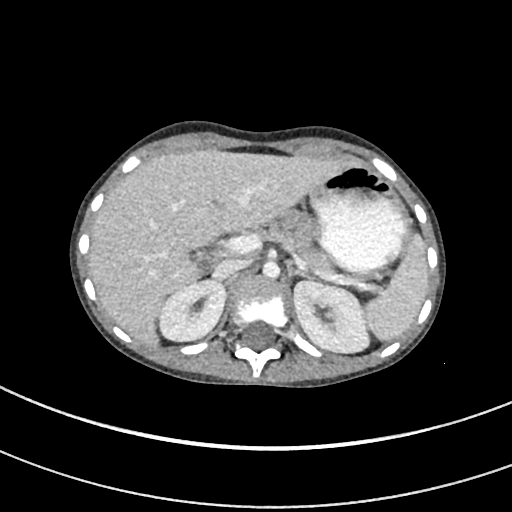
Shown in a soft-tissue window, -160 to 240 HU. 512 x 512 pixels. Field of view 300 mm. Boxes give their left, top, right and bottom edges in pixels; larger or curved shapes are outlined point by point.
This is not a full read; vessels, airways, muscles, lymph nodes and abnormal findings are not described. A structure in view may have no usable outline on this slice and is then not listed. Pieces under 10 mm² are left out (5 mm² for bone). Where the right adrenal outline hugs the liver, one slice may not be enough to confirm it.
Axial CT, 9-year-old female, contrast given.
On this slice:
Liver: outline (194, 151) (355, 163) (316, 181) (304, 195) (266, 223) (229, 233) (191, 251) (189, 257) (198, 278) (180, 285) (160, 303) (154, 321) (158, 344) (152, 346) (138, 341) (120, 327) (100, 301) (90, 265) (91, 230) (100, 208) (123, 177) (157, 156); about 80.7 cm² on this slice
Right kidney: outline (202, 280) (216, 280) (223, 285) (225, 291) (225, 303) (216, 324) (208, 333) (194, 340) (173, 341) (166, 338) (160, 329) (160, 308) (172, 294) (185, 286); about 10.8 cm² on this slice
Gallbladder: left=196, top=257, right=212, bottom=275
Spinal canal: left=241, top=321, right=275, bottom=350
Pancreas: outline (271, 224) (277, 224) (289, 234) (295, 246) (296, 252) (300, 256) (307, 256) (315, 251) (321, 253) (332, 266) (333, 272) (331, 274) (314, 273) (299, 256) (294, 253) (290, 253) (271, 240) (267, 235) (267, 228); about 3.5 cm² on this slice
Small intestine: left=280, top=210, right=316, bottom=254; about 3.6 cm² on this slice
Left adrenal gland: outline (283, 258) (289, 259) (295, 268) (300, 272) (317, 277) (319, 279) (315, 280) (297, 274) (289, 275)
Left kidney: outline (303, 280) (342, 288) (357, 299) (369, 339) (368, 345) (363, 350) (353, 353) (330, 351) (316, 345) (309, 338) (298, 320) (294, 305) (294, 287); about 14.1 cm² on this slice
Stomach: outline (361, 165) (374, 170) (391, 186) (409, 212) (411, 226) (407, 243) (392, 264) (373, 271) (347, 271) (339, 268) (321, 247) (316, 237) (316, 218) (308, 193) (320, 181); about 28.3 cm² on this slice
Spleen: outline (416, 232) (420, 234) (424, 242) (427, 256) (428, 283) (425, 298) (417, 316) (402, 333) (391, 339) (380, 341) (367, 322) (365, 306) (389, 284); about 13.1 cm² on this slice
Skeleton: left=79, top=235, right=88, bottom=253; left=84, top=280, right=95, bottom=299; left=91, top=194, right=103, bottom=210; left=114, top=327, right=130, bottom=341; left=122, top=156, right=139, bottom=171; left=182, top=343, right=206, bottom=354; outline (237, 346) (241, 348) (249, 348) (258, 354) (264, 350) (273, 348) (279, 352) (279, 356) (276, 358) (268, 359) (263, 365) (259, 374) (257, 376) (254, 376) (254, 371) (249, 361) (245, 358) (240, 358) (236, 356) (235, 353); left=239, top=297, right=286, bottom=326; left=294, top=335, right=320, bottom=356; left=374, top=159, right=395, bottom=179; left=381, top=343, right=399, bottom=356; left=415, top=205, right=425, bottom=222; left=418, top=300, right=431, bottom=322; left=428, top=248, right=437, bottom=267
Outer skin contour: outline (190, 120) (258, 132) (302, 126) (338, 128) (372, 143) (399, 166) (431, 206) (445, 256) (445, 278) (437, 313) (425, 335) (407, 354) (383, 369) (330, 385) (222, 385) (189, 381) (157, 371) (125, 355) (101, 334) (80, 301) (70, 268) (70, 238) (80, 205) (98, 178) (131, 146) (160, 128)